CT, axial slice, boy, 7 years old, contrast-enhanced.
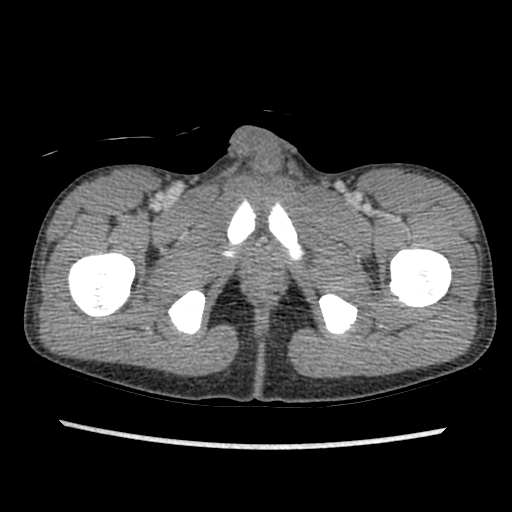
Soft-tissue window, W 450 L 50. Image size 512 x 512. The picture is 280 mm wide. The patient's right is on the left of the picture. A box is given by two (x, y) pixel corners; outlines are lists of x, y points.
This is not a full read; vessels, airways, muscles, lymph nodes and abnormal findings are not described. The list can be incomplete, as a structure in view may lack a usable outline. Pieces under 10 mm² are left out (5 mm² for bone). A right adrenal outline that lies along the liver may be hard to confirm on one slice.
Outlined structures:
- Right proximal femur: outline (107, 254) (120, 254) (129, 259) (134, 265) (133, 279) (126, 299) (116, 310) (104, 315) (91, 315) (80, 307) (72, 295) (69, 282) (70, 272) (72, 267) (83, 258)
- Rectum: (250, 273)-(273, 310)
- Left proximal femur: outline (407, 249) (435, 252) (447, 262) (450, 273) (449, 284) (444, 294) (436, 301) (426, 305) (409, 305) (391, 289) (392, 260) (398, 253)
- Other bones: (168, 290)-(205, 334); (227, 201)-(255, 243); outline (276, 204) (278, 204) (286, 213) (296, 232) (297, 243) (302, 252) (299, 258) (297, 259) (294, 259) (289, 254) (289, 249) (272, 233) (269, 228) (269, 216) (273, 206); (319, 293)-(357, 334)
- Outer skin contour: outline (245, 126) (258, 126) (273, 132) (290, 143) (311, 164) (328, 172) (367, 164) (408, 163) (431, 168) (455, 182) (479, 215) (491, 257) (496, 322) (493, 337) (481, 357) (454, 373) (380, 395) (350, 401) (277, 403) (192, 401) (153, 395) (84, 375) (39, 355) (26, 337) (24, 304) (34, 244) (44, 217) (57, 196) (82, 174) (105, 166) (138, 164) (182, 173) (203, 170) (223, 153) (233, 134)